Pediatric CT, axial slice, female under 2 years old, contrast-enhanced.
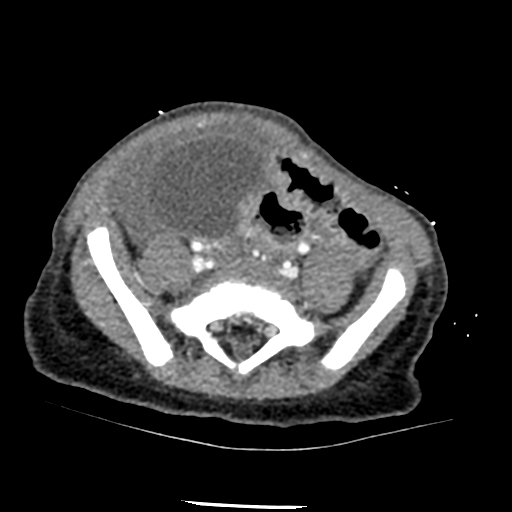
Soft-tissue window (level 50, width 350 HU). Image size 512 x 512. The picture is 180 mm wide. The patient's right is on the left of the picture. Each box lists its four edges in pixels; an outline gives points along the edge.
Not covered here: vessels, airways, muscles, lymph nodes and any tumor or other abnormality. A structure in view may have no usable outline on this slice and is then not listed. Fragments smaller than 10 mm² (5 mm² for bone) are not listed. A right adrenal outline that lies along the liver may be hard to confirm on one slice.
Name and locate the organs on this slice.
- Small intestine: left=178, top=126, right=218, bottom=140
- Large intestine: outline (273, 149) (311, 166) (353, 197) (382, 237) (383, 252) (376, 260) (368, 264) (359, 262) (341, 249) (311, 218) (309, 233) (298, 245) (286, 251) (269, 249) (252, 233) (238, 232) (242, 204) (270, 187) (270, 154)
- Urinary bladder: outline (205, 134) (230, 134) (254, 142) (263, 150) (268, 166) (263, 186) (253, 197) (239, 204) (229, 231) (215, 242) (202, 241) (162, 227) (150, 216) (146, 206) (148, 178) (158, 157) (181, 142)
- Skeleton: outline (98, 227) (104, 227) (108, 232) (112, 258) (123, 282) (146, 309) (169, 345) (172, 356) (162, 365) (154, 365) (146, 358) (133, 328) (94, 263) (87, 236); outline (226, 282) (259, 286) (275, 292) (293, 307) (301, 319) (312, 324) (312, 338) (303, 345) (287, 345) (247, 372) (241, 373) (238, 365) (280, 331) (277, 326) (253, 312) (241, 311) (211, 321) (205, 326) (209, 336) (235, 365) (232, 368) (218, 360) (205, 350) (198, 337) (182, 331) (172, 320) (171, 313); outline (390, 269) (397, 270) (403, 278) (405, 286) (403, 296) (379, 321) (346, 363) (336, 369) (327, 367) (322, 363) (322, 360) (347, 328) (359, 319) (376, 300)
- Outer skin contour: outline (209, 100) (252, 103) (285, 114) (344, 166) (412, 206) (433, 228) (445, 264) (447, 290) (439, 319) (421, 358) (418, 398) (407, 412) (375, 421) (291, 428) (185, 417) (121, 403) (60, 383) (44, 375) (31, 361) (23, 337) (24, 309) (46, 258) (55, 222) (79, 179) (104, 152) (142, 123) (172, 108)